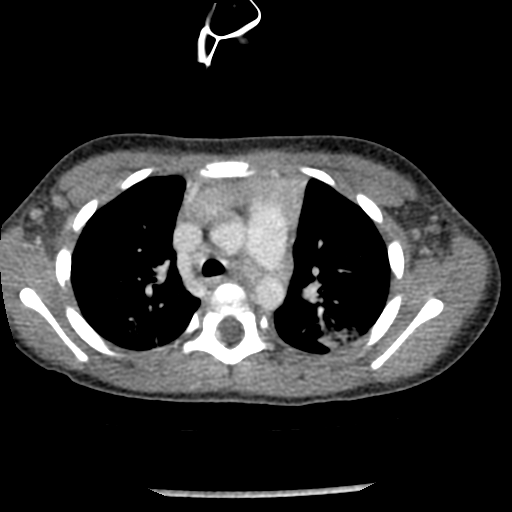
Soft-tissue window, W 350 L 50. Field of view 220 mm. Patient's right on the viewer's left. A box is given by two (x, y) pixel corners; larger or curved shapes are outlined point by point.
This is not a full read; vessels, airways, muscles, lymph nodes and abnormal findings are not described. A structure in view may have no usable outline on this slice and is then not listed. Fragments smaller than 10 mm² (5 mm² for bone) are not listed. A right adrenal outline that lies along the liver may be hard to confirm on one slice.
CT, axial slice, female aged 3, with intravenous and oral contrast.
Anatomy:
| Structure | Location |
|---|---|
| Right lung | outline (166, 176) (179, 176) (185, 183) (171, 234) (171, 247) (181, 284) (199, 304) (176, 337) (161, 344) (156, 341) (147, 349) (132, 349) (104, 337) (85, 318) (72, 285) (72, 256) (82, 231) (98, 210) (134, 185) (148, 178) with a hole (165, 259) (171, 261) (166, 280) (154, 287) (149, 298) (143, 290) (153, 279) (151, 269) |
| Thymus | outline (244, 178) (305, 178) (307, 180) (294, 228) (290, 227) (282, 204) (272, 196) (256, 196) (243, 201) (209, 202) (199, 206) (189, 218) (185, 216) (183, 212) (184, 202) (196, 188) |
| Vertebral canal | (215, 317)-(243, 344) |
| Left lung | outline (311, 180) (331, 187) (366, 214) (383, 241) (389, 264) (385, 302) (375, 321) (363, 333) (339, 326) (330, 316) (320, 291) (323, 285) (319, 278) (320, 269) (316, 265) (311, 268) (311, 280) (297, 293) (315, 306) (321, 332) (317, 341) (326, 348) (323, 353) (305, 351) (287, 343) (279, 335) (274, 321) (274, 315) (284, 302) (292, 282) (293, 248) (306, 187) |
| Bone | outline (24, 288) (32, 289) (35, 292) (65, 335) (87, 357) (85, 360) (81, 360) (76, 356) (52, 325) (38, 311) (23, 303) (19, 295); (56, 249)-(70, 285); outline (68, 308) (73, 309) (85, 321) (100, 338) (107, 349) (112, 353) (104, 353) (96, 349) (77, 333) (70, 323) (66, 314); (73, 200)-(97, 230); (121, 169)-(151, 188); outline (226, 283) (235, 284) (242, 290) (244, 295) (239, 300) (239, 306) (246, 308) (253, 314) (258, 337) (264, 344) (262, 349) (247, 355) (236, 363) (225, 363) (206, 351) (193, 349) (186, 352) (184, 350) (186, 343) (193, 341) (201, 334) (205, 316) (209, 312) (217, 311) (219, 304) (213, 300) (214, 293) (219, 286) with a hole (227, 315) (234, 316) (244, 328) (242, 340) (231, 350) (219, 343) (213, 334) (217, 323); (187, 314)-(198, 331); (201, 162)-(250, 176); (262, 320)-(266, 327); (302, 168)-(333, 184); (357, 194)-(382, 221); outline (397, 296) (399, 296) (400, 298) (400, 304) (395, 317) (385, 332) (376, 341) (369, 344) (368, 342) (370, 340) (374, 325) (389, 302); outline (432, 298) (439, 300) (442, 303) (443, 307) (441, 311) (437, 315) (431, 317) (418, 325) (381, 365) (376, 368) (372, 367) (372, 363) (390, 347) (413, 321) (424, 305); (388, 242)-(404, 278) |
| Body surface (skin) | outline (119, 133) (210, 138) (325, 134) (350, 136) (383, 145) (419, 168) (488, 241) (500, 272) (495, 310) (470, 348) (435, 377) (401, 391) (356, 400) (301, 406) (155, 401) (105, 393) (51, 371) (22, 351) (1, 305) (4, 301) (0, 282) (1, 222) (66, 154) (90, 140) |